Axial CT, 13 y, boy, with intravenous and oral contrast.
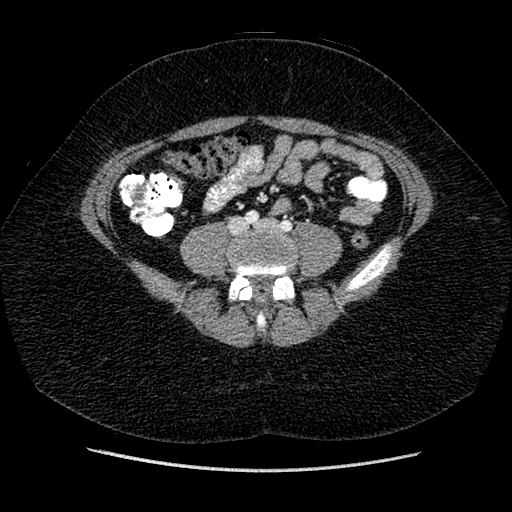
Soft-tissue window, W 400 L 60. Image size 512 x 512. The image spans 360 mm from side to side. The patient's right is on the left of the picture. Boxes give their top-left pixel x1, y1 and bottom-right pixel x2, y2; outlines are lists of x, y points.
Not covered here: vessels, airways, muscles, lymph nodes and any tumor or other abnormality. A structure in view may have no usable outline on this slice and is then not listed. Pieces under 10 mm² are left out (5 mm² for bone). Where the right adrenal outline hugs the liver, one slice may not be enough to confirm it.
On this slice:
- Large intestine: outline [241, 129, 251, 135, 252, 141, 238, 152, 224, 174, 198, 179, 180, 171, 177, 173, 184, 180, 184, 197, 178, 205, 166, 209, 174, 219, 167, 232, 150, 235, 130, 220, 130, 208, 118, 193, 118, 184, 126, 173, 139, 170, 147, 176, 160, 165, 162, 151, 185, 150, 218, 136, 231, 136]; x1=350 y1=229 x2=370 y2=249
- Small intestine: outline [282, 134, 290, 136, 294, 144, 311, 139, 319, 145, 323, 138, 334, 138, 341, 144, 375, 154, 384, 168, 381, 177, 387, 183, 387, 192, 381, 202, 382, 210, 373, 215, 373, 221, 369, 225, 357, 225, 339, 220, 341, 209, 354, 206, 357, 200, 346, 193, 346, 183, 365, 173, 354, 163, 322, 152, 314, 158, 300, 160, 302, 176, 297, 184, 278, 182, 278, 171, 275, 170, 269, 181, 256, 187, 249, 186, 245, 193, 236, 194, 219, 211, 203, 214, 206, 192, 228, 173, 239, 154, 253, 144, 259, 144, 263, 147, 262, 159, 265, 162, 274, 148, 275, 139]; x1=267 y1=196 x2=292 y2=216; x1=304 y1=160 x2=330 y2=193
- Bones: outline [251, 265, 260, 266, 262, 268, 266, 266, 269, 268, 273, 265, 286, 267, 285, 271, 280, 274, 254, 273, 250, 275, 243, 275, 242, 277, 249, 282, 249, 285, 251, 287, 251, 297, 249, 299, 240, 299, 238, 296, 234, 299, 231, 298, 230, 286, 238, 274, 238, 267, 247, 267]; x1=258 y1=314 x2=264 y2=325; x1=273 y1=276 x2=293 y2=299; outline [386, 247, 388, 247, 387, 249, 389, 256, 382, 271, 362, 285, 350, 289, 348, 287, 350, 282]
- Skin surface: outline [249, 36, 318, 42, 350, 52, 371, 64, 402, 87, 469, 155, 505, 204, 510, 217, 510, 294, 495, 344, 468, 395, 422, 425, 380, 439, 348, 443, 292, 439, 282, 435, 260, 435, 247, 441, 218, 445, 152, 443, 114, 433, 59, 407, 42, 394, 22, 359, 1, 294, 0, 240, 1, 225, 25, 187, 90, 106, 130, 71, 164, 54]